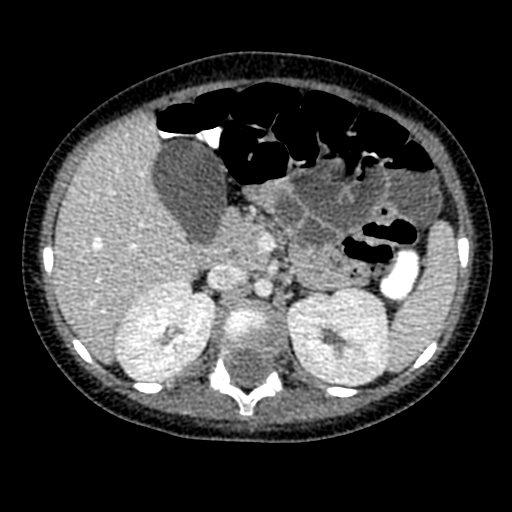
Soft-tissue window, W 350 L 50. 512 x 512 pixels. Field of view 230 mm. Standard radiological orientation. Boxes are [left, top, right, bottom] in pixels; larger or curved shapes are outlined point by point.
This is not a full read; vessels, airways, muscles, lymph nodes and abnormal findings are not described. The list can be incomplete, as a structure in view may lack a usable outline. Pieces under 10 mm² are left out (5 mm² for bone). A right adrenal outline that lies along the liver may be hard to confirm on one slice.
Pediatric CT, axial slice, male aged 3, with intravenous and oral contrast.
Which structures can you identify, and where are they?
- Vertebral canal: [228, 349, 267, 381]
- Liver: outline 144,113 149,116 160,146 150,163 151,186 183,230 193,257 194,276 183,281 156,283 131,301 115,327 112,362 108,363 90,353 58,306 53,289 55,231 66,190 87,153 115,129
- Gallbladder: outline 172,140 187,140 207,148 223,176 223,212 215,234 206,244 193,243 188,239 183,225 161,200 152,182 154,161 163,146
- Spleen: outline 438,220 449,224 455,241 457,275 451,304 438,336 405,367 390,371 388,364 392,323 399,307 420,283 427,264 429,234
- Pancreas: [233, 223, 264, 269]
- Duodenum: outline 230,206 237,207 240,212 239,221 231,239 231,248 235,261 234,263 220,262 201,268 196,262 195,251 200,246 209,245 215,239 225,212
- Small bowel: outline 265,80 319,88 385,112 410,130 432,156 441,189 441,212 414,245 395,248 388,268 371,283 331,290 315,289 300,283 293,274 290,246 282,232 225,171 218,150 219,139 232,113 236,95 246,86
- Large bowel: outline 225,87 235,88 236,93 229,117 219,132 215,148 190,137 162,139 157,134 153,118 158,110 170,103 180,102 208,90; [379, 249, 419, 299]
- Right kidney: outline 165,283 188,283 194,292 201,292 212,300 215,309 209,336 200,355 169,378 157,382 133,379 116,358 116,333 130,305 148,290
- Left kidney: outline 345,288 372,292 382,302 388,320 385,370 378,378 357,386 329,383 306,370 294,353 288,330 288,310 296,301 315,293 325,294
- Bone: [43, 247, 52, 271]; [73, 340, 91, 361]; [135, 382, 161, 393]; outline 220,359 229,376 231,384 245,395 249,395 256,388 263,385 273,372 275,372 277,375 281,391 273,395 265,395 258,399 250,408 250,414 241,413 240,404 234,397 227,393 221,392 219,389 215,389 211,385 210,377 215,371 217,363; [222, 311, 262, 334]; [327, 387, 355, 397]; [414, 343, 436, 367]; [458, 238, 468, 266]
- Body surface (skin): outline 242,51 287,52 328,58 361,68 398,86 425,105 453,134 475,170 487,203 492,238 491,278 481,319 465,351 449,373 417,402 379,423 339,437 293,444 200,441 170,436 123,420 91,401 64,375 42,343 26,303 22,280 26,214 46,162 67,133 101,103 151,75 198,58